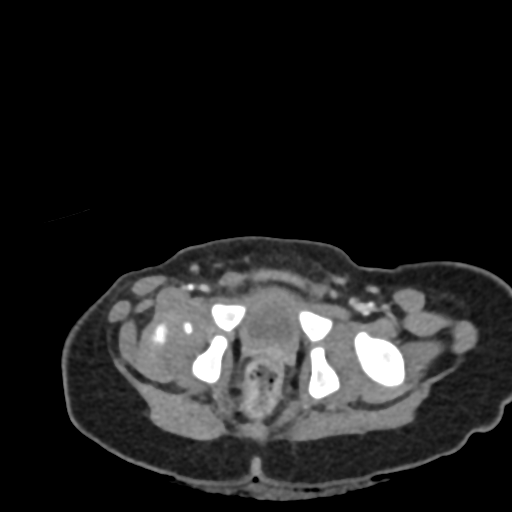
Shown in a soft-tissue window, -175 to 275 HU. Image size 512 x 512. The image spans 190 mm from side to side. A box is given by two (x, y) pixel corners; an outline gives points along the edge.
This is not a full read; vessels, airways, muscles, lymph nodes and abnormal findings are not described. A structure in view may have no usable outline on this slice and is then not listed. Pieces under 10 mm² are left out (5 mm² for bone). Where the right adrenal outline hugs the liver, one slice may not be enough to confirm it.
Transverse CT slice, female, younger than 2 years, with contrast.
Outlined structures:
- Urinary bladder: outline (267, 295) (276, 295) (284, 298) (295, 311) (299, 339) (296, 348) (292, 351) (275, 345) (251, 347) (245, 345) (241, 340) (240, 328) (248, 309) (256, 300)
- Rectum: (240, 356)-(284, 420)
- Uterus and cervix: (247, 346)-(291, 364)
- Right femoral head: (150, 322)-(167, 345); (183, 321)-(192, 334)
- Left femoral head: (354, 331)-(404, 386)
- Other bones: outline (217, 335) (223, 336) (226, 339) (227, 345) (221, 356) (220, 371) (218, 378) (214, 382) (208, 382) (197, 377) (192, 370) (192, 366) (197, 357) (209, 348) (211, 341); (212, 304)-(245, 331); (299, 311)-(331, 341); (309, 347)-(339, 398)
- Skin surface: outline (236, 236) (313, 240) (373, 266) (455, 260) (510, 279) (511, 398) (499, 420) (489, 429) (474, 433) (454, 451) (420, 467) (357, 483) (325, 487) (283, 487) (269, 485) (259, 479) (246, 479) (236, 485) (194, 485) (129, 463) (89, 439) (73, 422) (62, 387) (60, 361) (72, 325) (100, 294) (122, 276) (185, 248)